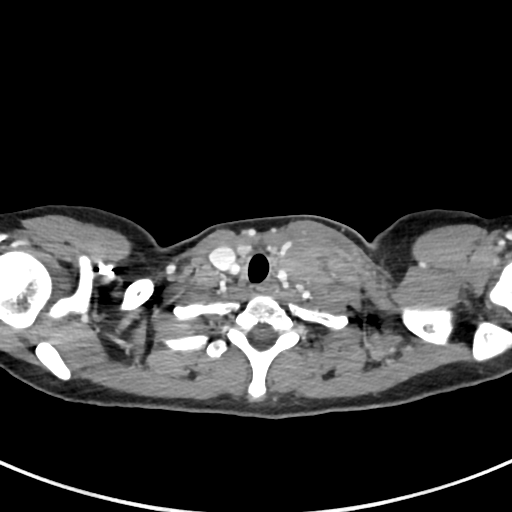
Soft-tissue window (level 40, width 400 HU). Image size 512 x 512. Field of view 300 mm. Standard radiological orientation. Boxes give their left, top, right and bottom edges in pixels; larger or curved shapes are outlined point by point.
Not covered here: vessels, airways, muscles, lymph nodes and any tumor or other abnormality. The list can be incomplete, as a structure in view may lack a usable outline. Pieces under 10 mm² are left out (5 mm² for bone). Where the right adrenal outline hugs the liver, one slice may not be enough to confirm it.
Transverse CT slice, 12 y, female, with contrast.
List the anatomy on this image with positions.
| Organ or tissue | Where |
|---|---|
| Vertebral canal | left=247, top=325, right=277, bottom=349 |
| Esophagus | left=254, top=277, right=278, bottom=292 |
| Bone | outline (14, 251) (27, 253) (36, 259) (45, 268) (51, 282) (48, 298) (32, 323) (23, 328) (16, 328) (5, 322) (1, 319) (0, 313) (1, 256); outline (41, 342) (47, 342) (58, 353) (69, 370) (70, 375) (67, 379) (57, 376) (36, 355) (36, 348); outline (82, 256) (85, 256) (89, 260) (91, 271) (93, 274) (91, 279) (91, 291) (89, 294) (86, 310) (83, 313) (77, 311) (68, 311) (59, 317) (53, 317) (49, 314) (52, 307) (59, 300) (71, 297) (78, 290) (80, 285) (81, 269) (79, 259); left=122, top=279, right=153, bottom=309; left=166, top=336, right=206, bottom=350; outline (215, 303) (234, 303) (238, 306) (236, 308) (229, 307) (227, 309) (229, 310) (222, 314) (200, 313) (186, 319) (179, 319) (174, 313) (174, 309) (178, 306) (185, 307) (192, 304) (209, 305); left=206, top=341, right=225, bottom=357; outline (258, 296) (271, 298) (291, 320) (290, 329) (299, 337) (291, 347) (279, 352) (270, 362) (264, 378) (265, 391) (261, 395) (254, 397) (248, 391) (253, 376) (250, 361) (245, 353) (230, 340) (228, 332) (232, 328) (240, 331) (256, 351) (263, 352) (271, 348) (286, 331) (276, 329) (264, 320) (258, 320) (248, 329) (244, 329) (236, 322) (236, 318) (246, 309) (250, 301); outline (290, 304) (297, 306) (299, 308) (316, 311) (319, 313) (327, 313) (333, 316) (345, 316) (347, 323) (343, 327) (337, 329) (318, 321) (304, 319) (291, 310) (289, 306); left=403, top=309, right=451, bottom=344; left=473, top=323, right=510, bottom=359; outline (510, 263) (510, 310) (503, 305) (495, 303) (490, 298) (490, 293) (499, 281) (504, 268) |
| Body surface (skin) | outline (48, 205) (106, 210) (131, 220) (158, 241) (168, 244) (216, 224) (269, 216) (322, 216) (364, 236) (374, 236) (399, 218) (421, 210) (459, 210) (480, 216) (510, 215) (510, 375) (401, 405) (283, 419) (106, 407) (54, 397) (0, 367) (0, 216) (2, 212) |